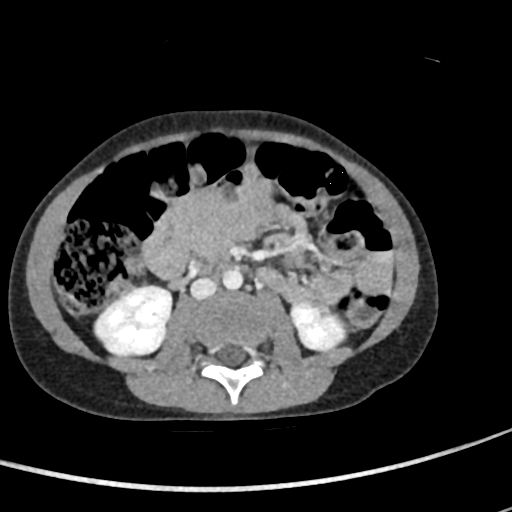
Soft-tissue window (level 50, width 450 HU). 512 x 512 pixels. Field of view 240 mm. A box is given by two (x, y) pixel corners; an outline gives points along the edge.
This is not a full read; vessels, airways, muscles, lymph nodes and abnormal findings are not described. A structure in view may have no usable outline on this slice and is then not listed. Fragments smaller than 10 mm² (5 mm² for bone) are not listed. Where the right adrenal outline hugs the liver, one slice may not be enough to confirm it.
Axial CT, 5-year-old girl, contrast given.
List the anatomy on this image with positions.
Large intestine at outline (210, 131) (228, 133) (241, 139) (246, 148) (245, 164) (228, 172) (211, 187) (182, 195) (173, 201) (140, 245) (139, 254) (146, 275) (139, 287) (126, 291) (90, 313) (70, 313) (54, 291) (51, 269) (64, 218) (81, 190) (103, 166) (118, 156); outline (265, 141) (313, 148) (331, 155) (349, 173) (349, 191) (330, 201) (317, 216) (302, 214) (256, 166) (252, 151) (256, 145); outline (358, 190) (364, 193) (384, 220) (393, 241) (393, 249) (375, 251) (357, 260) (344, 261) (332, 258) (321, 251) (318, 244) (319, 232) (330, 217) (334, 205); (335, 287)-(390, 334). The right kidney is at outline (152, 285) (166, 289) (172, 299) (171, 312) (165, 324) (161, 344) (155, 351) (144, 356) (111, 353) (94, 331) (96, 320) (106, 308) (126, 294). Small intestine at outline (249, 161) (302, 217) (310, 241) (298, 239) (289, 245) (279, 240) (264, 241) (275, 233) (288, 236) (296, 233) (296, 229) (287, 223) (273, 219) (265, 221) (255, 229) (254, 239) (232, 245) (228, 249) (229, 258) (220, 259) (208, 273) (200, 275) (196, 261) (190, 259) (186, 264) (185, 284) (179, 289) (171, 289) (145, 264) (143, 243) (152, 236) (177, 200) (215, 187) (231, 172) (244, 168); outline (392, 252) (393, 269) (389, 292) (366, 293) (359, 286) (354, 285) (340, 296) (330, 309) (307, 301) (287, 301) (256, 274) (260, 266) (270, 265) (284, 276) (306, 285) (317, 271) (354, 268) (375, 253). Duodenum: (212, 261)-(234, 281). Left kidney: (291, 303)-(346, 351). Bones at outline (255, 361) (261, 362) (260, 367) (262, 370) (262, 374) (252, 378) (242, 386) (238, 393) (237, 402) (235, 404) (232, 403) (230, 394) (227, 389) (219, 381) (202, 374) (203, 369) (211, 364) (223, 366) (235, 371) (243, 367) (249, 366). Skin surface at outline (240, 109) (279, 112) (318, 126) (378, 168) (405, 196) (427, 237) (437, 280) (437, 316) (423, 352) (400, 378) (359, 403) (303, 417) (255, 421) (131, 421) (88, 413) (56, 399) (42, 389) (24, 368) (14, 347) (9, 324) (11, 265) (19, 238) (35, 208) (86, 155) (132, 124) (172, 112).